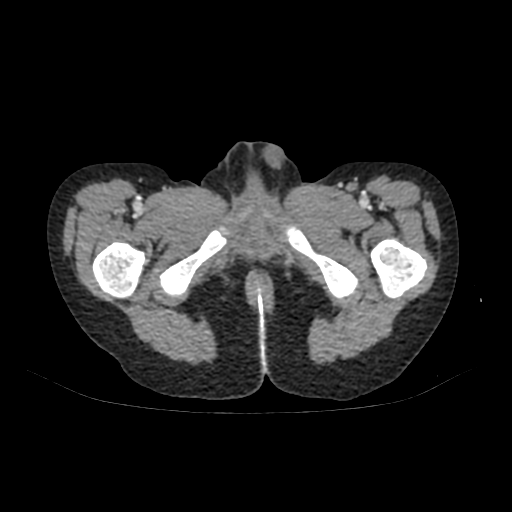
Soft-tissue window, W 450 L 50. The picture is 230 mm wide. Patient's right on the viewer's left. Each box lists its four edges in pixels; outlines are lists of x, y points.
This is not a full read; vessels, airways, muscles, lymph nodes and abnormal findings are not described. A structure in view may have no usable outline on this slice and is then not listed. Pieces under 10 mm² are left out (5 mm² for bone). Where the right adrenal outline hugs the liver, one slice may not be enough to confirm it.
Pediatric CT, axial slice, boy, 5 years old, with intravenous contrast.
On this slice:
[{"structure": "gonad", "location": ["left=263, top=145, right=282, bottom=166"]},
{"structure": "upper right femur", "location": ["outline (113, 243) (127, 244) (143, 254) (141, 269) (136, 284) (133, 290) (124, 297) (106, 292) (100, 286) (94, 274) (94, 261) (96, 257)"]},
{"structure": "upper left femur", "location": ["outline (385, 240) (397, 242) (415, 252) (425, 263) (425, 268) (420, 279) (398, 296) (390, 296) (385, 292) (371, 258) (372, 250)"]},
{"structure": "remaining bones", "location": ["outline (214, 230) (217, 230) (220, 233) (225, 239) (225, 243) (220, 249) (198, 266) (186, 289) (182, 293) (172, 295) (166, 292) (160, 284) (160, 275) (171, 266) (195, 253) (201, 247) (209, 234)", "outline (291, 227) (299, 230) (303, 234) (311, 249) (316, 254) (332, 259) (347, 268) (354, 275) (357, 279) (357, 284) (351, 293) (342, 297) (337, 297) (329, 290) (319, 266) (310, 257) (297, 250) (288, 240) (287, 231)"]},
{"structure": "body surface (skin)", "location": ["outline (247, 142) (275, 146) (310, 177) (321, 176) (353, 162) (409, 164) (432, 175) (447, 193) (455, 215) (458, 238) (457, 274) (450, 300) (435, 330) (412, 361) (399, 375) (378, 389) (348, 400) (301, 397) (274, 387) (264, 387) (237, 399) (219, 401) (165, 395) (141, 385) (128, 375) (82, 329) (64, 301) (50, 262) (47, 222) (52, 200) (67, 178) (91, 165) (129, 162) (148, 164) (181, 179) (194, 179) (206, 173) (232, 148)"]}]